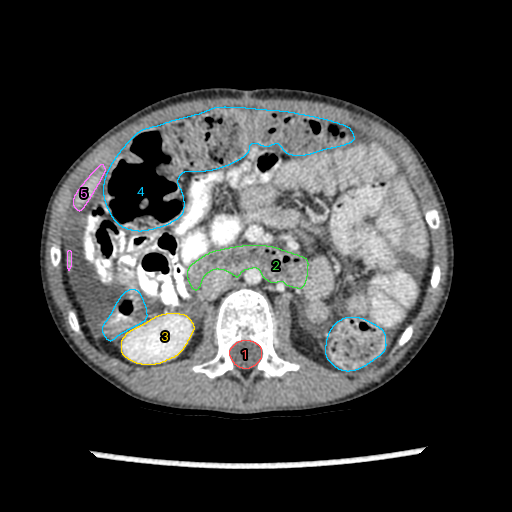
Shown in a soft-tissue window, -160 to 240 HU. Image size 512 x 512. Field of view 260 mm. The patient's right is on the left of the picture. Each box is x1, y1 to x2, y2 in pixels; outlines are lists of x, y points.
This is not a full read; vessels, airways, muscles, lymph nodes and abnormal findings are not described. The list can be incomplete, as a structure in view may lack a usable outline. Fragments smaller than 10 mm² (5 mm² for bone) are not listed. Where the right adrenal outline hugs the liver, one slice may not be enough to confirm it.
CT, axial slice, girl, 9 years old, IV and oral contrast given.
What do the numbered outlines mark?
1: vertebral canal
2: duodenum
3: right kidney
4: large bowel
5: liver
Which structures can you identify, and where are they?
Vertebral canal: x1=229 y1=340 x2=261 y2=368
Liver: x1=67 y1=250 x2=71 y2=270; outline [100, 164, 103, 164, 105, 171, 90, 198, 84, 207, 79, 211, 73, 205, 74, 195, 89, 175]; area 2.0 cm²
Duodenum: outline [242, 245, 272, 246, 306, 258, 308, 265, 304, 285, 297, 288, 286, 285, 282, 281, 270, 282, 262, 276, 257, 268, 253, 267, 245, 269, 237, 277, 223, 269, 213, 269, 203, 277, 198, 289, 195, 290, 191, 287, 187, 278, 187, 270, 192, 263, 209, 252]; area 8.7 cm²
Small bowel: outline [367, 141, 381, 144, 402, 169, 429, 237, 426, 259, 402, 251, 398, 254, 401, 267, 417, 282, 419, 294, 407, 316, 396, 327, 386, 329, 367, 316, 350, 313, 345, 307, 346, 298, 353, 292, 365, 290, 376, 271, 358, 259, 343, 256, 334, 246, 330, 217, 337, 193, 281, 192, 276, 203, 298, 209, 301, 212, 300, 226, 286, 229, 261, 223, 245, 225, 233, 242, 209, 249, 183, 268, 183, 279, 191, 298, 175, 306, 167, 305, 134, 286, 103, 284, 85, 256, 84, 220, 90, 206, 99, 200, 114, 225, 123, 231, 142, 233, 160, 230, 174, 224, 185, 213, 187, 187, 192, 175, 229, 168, 245, 159, 253, 145, 294, 159]; x1=302 y1=254 x2=334 y2=324; area 79.5 cm²
Large bowel: outline [129, 289, 135, 289, 140, 293, 146, 307, 147, 316, 144, 321, 121, 333, 110, 341, 104, 336, 102, 332, 102, 326, 120, 296]; outline [224, 106, 288, 111, 331, 120, 349, 127, 354, 139, 344, 145, 305, 155, 288, 154, 277, 143, 269, 146, 252, 143, 243, 157, 228, 165, 205, 171, 185, 171, 179, 176, 177, 182, 184, 207, 177, 219, 141, 231, 119, 225, 106, 206, 103, 184, 111, 163, 125, 144, 142, 129]; outline [345, 317, 359, 317, 375, 324, 383, 330, 386, 344, 384, 351, 379, 356, 366, 365, 349, 371, 335, 367, 325, 354, 326, 339, 330, 329, 337, 321]; area 47.4 cm²
Right kidney: outline [166, 313, 184, 314, 193, 323, 194, 329, 183, 349, 174, 357, 155, 364, 136, 363, 125, 357, 121, 352, 121, 340, 125, 334, 155, 316]; area 7.1 cm²
Bone: x1=51 y1=247 x2=59 y2=265; x1=70 y1=312 x2=78 y2=330; outline [242, 289, 257, 292, 267, 302, 274, 323, 273, 349, 280, 359, 297, 365, 299, 367, 296, 370, 288, 370, 280, 376, 267, 376, 263, 370, 258, 369, 263, 356, 261, 346, 253, 340, 237, 340, 228, 350, 233, 366, 230, 370, 211, 378, 203, 372, 194, 371, 195, 366, 201, 366, 202, 369, 213, 372, 219, 364, 225, 362, 224, 357, 220, 356, 217, 361, 209, 363, 218, 353, 216, 333, 218, 315, 225, 299]; x1=399 y1=327 x2=412 y2=344; x1=426 y1=210 x2=439 y2=227; x1=431 y1=266 x2=440 y2=287
Body surface (skin): outline [207, 88, 295, 89, 351, 102, 398, 129, 416, 148, 433, 175, 444, 200, 452, 232, 453, 269, 449, 293, 435, 327, 419, 351, 394, 377, 373, 391, 327, 407, 252, 414, 155, 405, 126, 394, 92, 370, 72, 350, 56, 326, 44, 294, 40, 270, 44, 216, 56, 185, 90, 145, 126, 118, 170, 96]